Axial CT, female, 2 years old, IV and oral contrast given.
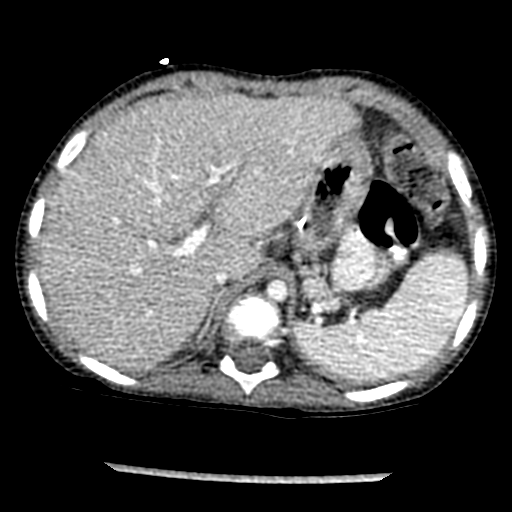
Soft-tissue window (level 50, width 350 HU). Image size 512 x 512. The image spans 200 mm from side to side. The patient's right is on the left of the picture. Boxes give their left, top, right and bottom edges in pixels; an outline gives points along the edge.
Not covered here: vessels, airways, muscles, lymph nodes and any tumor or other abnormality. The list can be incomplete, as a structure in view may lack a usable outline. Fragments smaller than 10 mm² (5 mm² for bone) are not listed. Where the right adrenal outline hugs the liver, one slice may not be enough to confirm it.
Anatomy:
The liver is at outline (191, 90) (224, 90) (260, 97) (330, 94) (354, 107) (357, 123) (324, 153) (295, 213) (253, 238) (252, 247) (259, 259) (257, 268) (213, 293) (196, 328) (175, 353) (143, 373) (128, 373) (80, 350) (52, 318) (39, 273) (43, 219) (56, 185) (93, 135) (133, 104). Right adrenal: outline (216, 295) (219, 295) (219, 298) (213, 309) (209, 331) (201, 343) (195, 347) (194, 346) (198, 335) (207, 319) (213, 299). Vertebral canal: left=231, top=339, right=268, bottom=369. Stomach at outline (351, 135) (357, 136) (367, 148) (371, 162) (369, 173) (347, 219) (331, 244) (322, 251) (305, 253) (294, 240) (292, 222) (304, 206) (324, 162). The spleen is at outline (437, 252) (450, 252) (464, 261) (467, 268) (466, 291) (453, 330) (425, 365) (392, 378) (357, 380) (328, 373) (304, 355) (292, 327) (294, 319) (327, 326) (348, 321) (370, 308) (378, 310) (389, 301) (418, 261). The pancreas is at outline (299, 256) (309, 260) (315, 260) (318, 263) (323, 278) (332, 291) (336, 294) (339, 300) (338, 305) (334, 309) (327, 309) (302, 292) (297, 264) (297, 259). Small bowel at outline (372, 177) (384, 180) (412, 209) (420, 226) (420, 240) (406, 265) (393, 271) (384, 285) (366, 292) (341, 294) (332, 286) (330, 265) (338, 240) (352, 220). The large bowel is at outline (393, 127) (418, 142) (438, 164) (449, 183) (452, 193) (450, 208) (446, 215) (435, 223) (427, 221) (386, 177) (382, 162) (382, 140) (384, 133). The bone is at left=28, top=273, right=46, bottom=319; left=29, top=199, right=43, bottom=237; left=58, top=132, right=85, bottom=172; left=81, top=356, right=134, bottom=384; outline (226, 356) (233, 362) (235, 369) (244, 374) (251, 375) (259, 373) (262, 371) (263, 367) (269, 362) (274, 364) (277, 373) (271, 377) (261, 380) (249, 392) (246, 392) (239, 381) (232, 376) (228, 375) (221, 369) (220, 363); left=229, top=297, right=278, bottom=338; left=347, top=382, right=405, bottom=401; left=448, top=154, right=471, bottom=206; left=454, top=302, right=475, bottom=346; left=474, top=228, right=486, bottom=273. Body surface (skin) at outline (184, 62) (267, 74) (316, 68) (365, 70) (403, 85) (445, 123) (471, 161) (485, 193) (495, 230) (497, 271) (483, 326) (463, 360) (442, 383) (402, 405) (361, 415) (326, 417) (280, 409) (224, 407) (129, 395) (67, 371) (46, 352) (26, 318) (14, 269) (16, 232) (30, 187) (64, 133) (97, 100) (143, 72).